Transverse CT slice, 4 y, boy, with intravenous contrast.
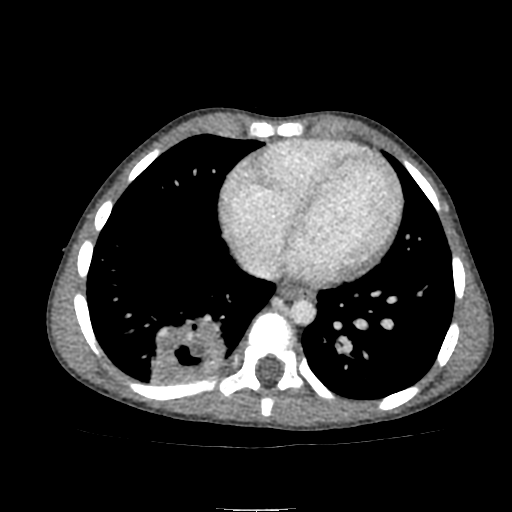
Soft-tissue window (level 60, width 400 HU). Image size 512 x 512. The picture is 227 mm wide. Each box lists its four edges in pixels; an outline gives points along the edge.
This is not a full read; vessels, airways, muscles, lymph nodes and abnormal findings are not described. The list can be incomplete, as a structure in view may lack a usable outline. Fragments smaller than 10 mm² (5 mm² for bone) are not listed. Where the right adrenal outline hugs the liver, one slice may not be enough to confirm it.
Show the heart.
Outline (292, 139) (336, 139) (362, 144) (379, 154) (397, 178) (402, 198) (401, 212) (389, 246) (372, 266) (352, 279) (320, 287) (261, 278) (245, 270) (228, 246) (219, 217) (219, 200) (226, 179) (248, 155) (270, 144); area 43.4 cm².
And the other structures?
- Right lung: outline (202, 133) (263, 143) (227, 174) (219, 191) (217, 210) (222, 237) (236, 263) (248, 274) (274, 283) (275, 293) (252, 319) (230, 352) (221, 338) (219, 326) (208, 314) (188, 319) (179, 326) (162, 327) (155, 335) (155, 355) (151, 360) (149, 380) (144, 382) (116, 367) (98, 343) (86, 300) (88, 270) (98, 235) (122, 192) (160, 154) (181, 140); area 53.5 cm²
- Vertebral canal: left=256, top=356, right=283, bottom=383
- Esophagus: left=285, top=286, right=313, bottom=299
- Left lung: outline (387, 154) (407, 171) (437, 213) (451, 254) (453, 312) (435, 360) (423, 376) (412, 385) (384, 397) (354, 399) (335, 393) (314, 374) (301, 340) (304, 329) (318, 313) (318, 293) (361, 278) (379, 264) (396, 238) (404, 211) (404, 194) (398, 174) (385, 156) with a hole (356, 317) (365, 319) (370, 327) (359, 330) (351, 322) with a hole (383, 317) (393, 320) (391, 330) (385, 330) (379, 324) with a hole (340, 333) (354, 345) (351, 358) (339, 354) (333, 346); area 36.3 cm²
- Bone: outline (77, 294) (81, 295) (85, 300) (91, 329) (94, 337) (94, 344) (98, 353) (96, 353) (90, 347) (78, 323) (74, 309) (74, 298); left=77, top=241, right=92, bottom=276; left=94, top=201, right=111, bottom=230; outline (154, 150) (157, 150) (158, 153) (153, 160) (133, 179) (129, 180) (129, 174) (132, 169) (143, 158); outline (203, 380) (207, 380) (210, 382) (215, 381) (215, 383) (211, 389) (167, 400) (147, 398) (134, 391) (130, 385) (141, 384) (167, 386) (194, 383); outline (267, 313) (276, 313) (288, 325) (291, 332) (290, 345) (286, 348) (295, 355) (296, 374) (302, 383) (298, 387) (280, 389) (278, 382) (284, 373) (285, 364) (273, 353) (267, 353) (257, 360) (254, 368) (255, 376) (259, 382) (259, 387) (256, 390) (242, 387) (227, 396) (224, 395) (219, 387) (221, 382) (241, 369) (244, 363) (244, 352) (249, 345) (249, 334) (252, 327) (260, 316); left=250, top=123, right=273, bottom=137; left=261, top=398, right=273, bottom=415; left=277, top=123, right=301, bottom=136; outline (303, 359) (305, 359) (307, 366) (315, 377) (332, 395) (331, 398) (326, 398) (319, 395) (302, 375) (299, 369) (299, 365); left=379, top=387, right=417, bottom=409; outline (405, 161) (408, 162) (427, 183) (438, 202) (439, 209) (437, 209) (434, 206) (414, 179) (406, 167) (404, 163); left=438, top=324, right=459, bottom=365; left=452, top=257, right=465, bottom=297
- Body surface (skin): outline (208, 108) (231, 108) (270, 116) (325, 111) (357, 114) (388, 129) (428, 166) (451, 202) (491, 310) (491, 349) (472, 379) (444, 399) (403, 417) (342, 429) (287, 431) (159, 415) (103, 395) (80, 382) (63, 367) (49, 340) (47, 308) (60, 260) (78, 222) (103, 184) (137, 148) (172, 121)